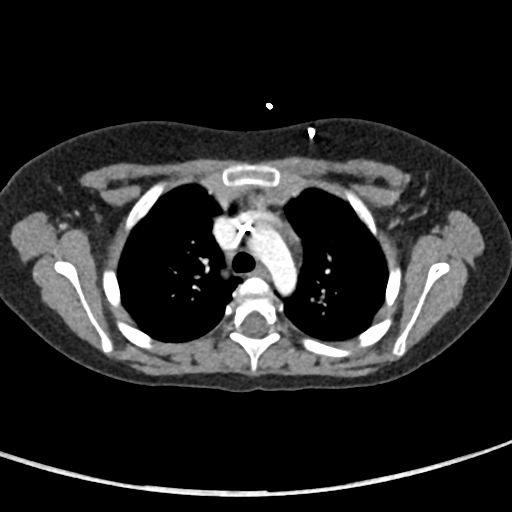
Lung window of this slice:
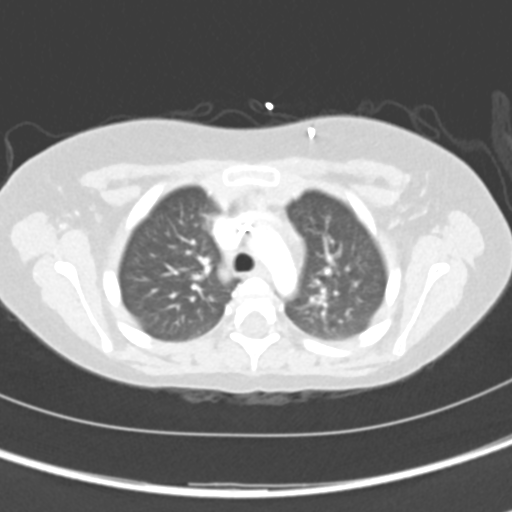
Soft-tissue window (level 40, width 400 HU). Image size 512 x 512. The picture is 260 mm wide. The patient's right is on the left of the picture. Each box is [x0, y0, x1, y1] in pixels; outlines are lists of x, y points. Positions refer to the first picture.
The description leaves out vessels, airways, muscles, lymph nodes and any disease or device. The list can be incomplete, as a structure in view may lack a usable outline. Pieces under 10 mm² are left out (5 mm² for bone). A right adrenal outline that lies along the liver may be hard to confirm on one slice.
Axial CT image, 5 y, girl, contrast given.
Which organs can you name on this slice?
Right lung, vertebral canal, thymus, esophagus and left lung.
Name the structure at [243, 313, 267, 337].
Vertebral canal.
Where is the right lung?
Outline 190,184 202,187 219,207 220,212 210,219 210,231 223,260 219,274 224,280 236,277 239,281 231,292 223,315 209,331 187,341 162,341 142,330 123,305 118,266 134,227 162,196 with a hole 201,257 209,259 210,270 206,274 199,260.
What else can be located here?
- Thymus: [247, 191, 266, 209]
- Esophagus: [254, 264, 266, 278]
- Left lung: outline 309,188 321,190 347,203 376,240 385,260 387,282 383,301 369,325 347,339 325,340 309,335 285,313 284,301 296,289 303,262 302,240 287,216 286,205
- Bone: outline 58,261 67,262 74,267 77,274 81,293 89,311 98,326 109,340 111,346 111,349 109,351 104,350 102,346 102,338 91,321 75,286 66,276 56,271 54,265; [104, 272, 119, 305]; outline 120,323 123,323 145,334 149,338 149,347 139,346 128,339 121,331 119,327; outline 156,186 161,187 161,191 156,199 144,214 137,218 131,225 128,226 127,220 134,207 150,190; [223, 165, 279, 185]; outline 232,333 238,333 251,339 263,339 272,333 276,333 279,337 278,339 268,345 258,355 256,359 255,368 253,369 250,355 239,342 230,337; outline 249,299 267,299 268,302 274,308 275,320 272,323 269,323 258,310 253,309 236,326 234,322 236,309 246,300; [239, 278, 267, 294]; [305, 340, 347, 356]; outline 349,194 357,199 371,216 375,228 374,232 365,219 351,204 348,198; outline 386,320 389,320 389,325 380,338 371,344 362,345 360,336 372,326; [386, 270, 399, 305]; outline 442,262 446,263 449,266 449,269 439,276 432,283 426,292 419,311 405,337 403,352 401,354 395,353 394,348 396,342 410,322 424,292 430,268 434,264
- Body surface (skin): outline 330,117 360,118 387,124 445,150 472,171 510,224 510,282 455,342 410,373 377,385 340,389 237,392 135,384 76,363 49,345 1,304 1,184 40,153 84,132 133,121 166,120 252,130